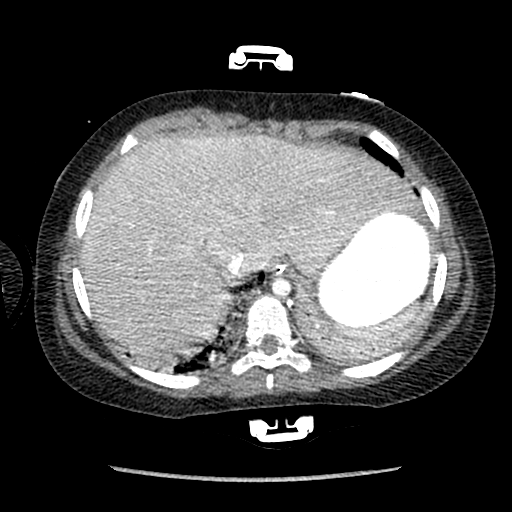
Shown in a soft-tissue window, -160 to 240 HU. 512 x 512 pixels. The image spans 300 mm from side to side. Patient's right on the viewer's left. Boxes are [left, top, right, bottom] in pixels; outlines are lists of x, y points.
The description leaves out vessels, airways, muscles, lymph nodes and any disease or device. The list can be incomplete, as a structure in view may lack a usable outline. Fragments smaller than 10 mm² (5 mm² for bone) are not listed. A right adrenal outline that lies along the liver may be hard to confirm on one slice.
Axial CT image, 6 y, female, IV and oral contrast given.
On this slice:
Liver at outline 246,135 267,136 303,147 348,152 375,160 413,191 425,217 402,210 374,213 353,230 313,276 302,272 283,254 266,267 232,278 225,306 214,326 201,340 182,351 150,355 125,346 106,330 96,316 82,270 84,238 101,188 131,152 151,140; 154.3 cm². Spinal canal: [259, 335, 279, 352]. Esophagus at [269, 262, 287, 277]. The stomach is at outline 384,213 406,214 426,231 429,272 425,287 420,296 382,321 365,326 345,325 320,304 320,279 328,264 355,233; 31.8 cm². Spleen at outline 418,302 420,303 420,306 417,315 405,327 388,335 373,339 358,339 338,331 335,327 336,324 344,328 356,329 364,329 378,326 402,313; 3.6 cm². The left lung is at outline 362,138 367,138 371,140 394,158 399,164 399,169 395,171 370,155 360,144 360,140; 1.8 cm². Bones: outline 74,269 76,269 79,272 83,280 89,303 88,315 83,310 74,290 72,280; [75, 192, 92, 236]; [121, 135, 137, 152]; outline 134,368 144,369 151,372 170,374 179,378 184,376 191,376 197,379 197,383 186,388 168,387 146,379 135,371 133,369; outline 286,347 289,347 296,354 302,354 309,361 309,367 304,371 300,371 288,363 282,363 273,367 252,365 238,374 232,371 232,366 249,352 260,351 269,356; [246, 296, 290, 345]; [266, 374, 272, 387]; outline 396,353 399,354 399,358 389,367 375,375 364,377 352,377 344,373 349,368 368,364; outline 375,130 393,144 397,150 397,155 393,155 383,149 370,137 370,134; outline 423,188 429,191 437,205 439,212 439,223 437,226 430,219 422,202 421,192; [433, 254, 446, 303]. The skin surface is at [1, 241, 22, 316]; outline 192,89 364,94 406,116 441,145 477,199 489,233 495,268 495,297 487,333 474,356 457,374 421,397 387,407 320,406 311,403 288,407 272,405 265,409 251,408 182,419 153,417 99,403 77,392 60,378 41,347 29,304 34,290 32,263 36,241 56,181 86,140 113,115 150,96.